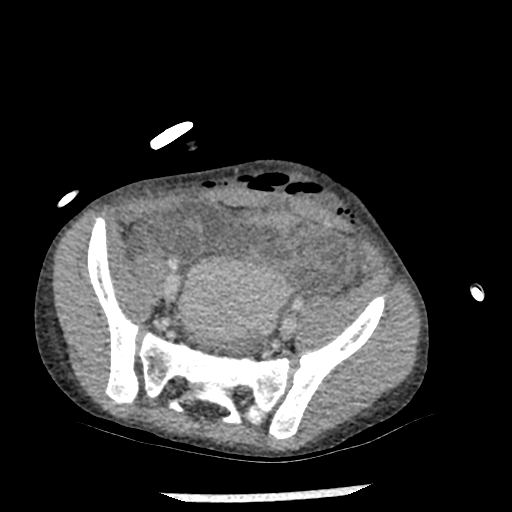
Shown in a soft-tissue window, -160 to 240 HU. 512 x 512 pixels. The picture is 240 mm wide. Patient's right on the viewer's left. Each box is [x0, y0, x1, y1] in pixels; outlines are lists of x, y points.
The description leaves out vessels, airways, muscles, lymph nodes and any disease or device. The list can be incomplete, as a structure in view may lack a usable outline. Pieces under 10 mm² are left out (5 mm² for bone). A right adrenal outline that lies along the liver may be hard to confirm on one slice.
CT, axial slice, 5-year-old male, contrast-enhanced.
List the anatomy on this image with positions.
Small bowel at outline 190,201 222,208 273,208 297,214 359,242 363,248 359,267 340,289 312,295 300,290 283,268 272,263 220,251 205,251 185,262 151,253 132,242 130,229 136,221 166,206. Large bowel: outline 216,255 275,266 293,285 292,293 278,310 275,329 252,349 236,351 197,343 185,334 180,324 178,304 190,268 198,261. Bone at outline 97,218 101,218 105,225 106,258 114,297 124,317 138,328 133,361 137,391 130,402 117,402 106,393 111,364 109,324 93,288 87,261 89,242; outline 148,333 217,358 253,362 285,358 288,371 283,393 264,417 253,421 246,415 256,403 253,388 241,383 222,387 239,416 239,422 224,421 231,413 229,409 199,397 205,391 205,384 202,381 192,382 184,375 173,375 156,395 150,396 140,355 143,339; [170, 401, 181, 411]; outline 378,297 382,297 384,303 375,328 358,349 336,364 324,376 308,401 295,432 286,438 277,438 270,433 274,416 293,385 293,376 300,367 300,358 332,342 358,318 370,302. The body surface (skin) is at outline 255,162 298,164 324,174 351,191 375,218 411,276 425,307 427,362 413,396 390,418 338,445 290,457 234,455 177,443 101,419 81,408 50,375 36,340 36,289 44,259 57,234 84,206 122,186 149,178.